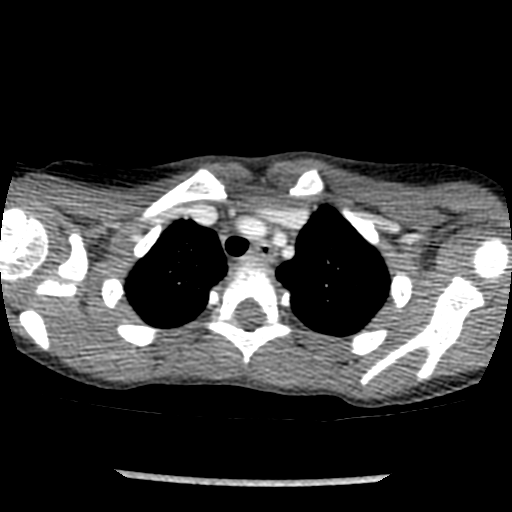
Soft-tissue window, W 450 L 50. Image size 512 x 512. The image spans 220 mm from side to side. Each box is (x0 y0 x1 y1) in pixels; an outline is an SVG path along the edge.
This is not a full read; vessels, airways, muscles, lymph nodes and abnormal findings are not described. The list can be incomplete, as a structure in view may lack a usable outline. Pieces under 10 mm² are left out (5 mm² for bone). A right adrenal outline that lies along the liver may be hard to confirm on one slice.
CT, axial slice, 4 y, girl, with intravenous and oral contrast.
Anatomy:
Right lung: outline M178 220H191L212 230L224 249L227 268L225 274L209 288L207 302L196 316L180 325L157 327L146 322L130 303L126 282L135 265L164 231Z; about 13.8 cm² on this slice. Spinal canal: outline M246 301H253L257 303L263 312V316L260 322L252 327H244L240 325L235 319V314L238 306L242 302Z. Esophagus: outline M258 241H268L275 246L277 250V258L273 263L259 264L250 261L247 258L252 246L255 242Z; about 1.1 cm² on this slice. The left lung is at outline M322 206L337 211L375 249L389 279L387 295L379 308L359 329L346 335L324 333L305 324L292 309L290 290L276 275L278 267L294 257L300 231Z; about 17.7 cm² on this slice. Skeleton at outline M12 208L20 209L26 216H31L37 220L43 226L47 237V254L44 259L32 270L31 275L18 277L14 280L2 277L1 264L3 262L0 256L4 214L6 210Z; outline M29 309L33 310L41 318L45 326L48 339L47 348H43L37 343L20 322V315Z; outline M74 233L78 234L81 238L87 259V269L83 278L74 284L76 288L75 292L70 296L38 294L36 292L38 286L43 284L47 279L56 281L60 285L73 281L72 279L63 278L57 273V271L58 267L64 263L71 255L72 246L69 241V237Z; (102 278 122 307); outline M125 324L141 325L151 329L152 337L150 342L146 345H137L130 341H127L120 335L118 331V328Z; (133 225 161 256); outline M200 169L207 170L223 186V190L226 195L225 198L216 195H204L194 200L175 203L165 209H158L151 212L150 211V209L161 200L165 194L193 176Z; outline M242 268L254 271L259 268L265 270L263 273L276 297L277 317L275 322L289 330L285 335L269 339L259 346L247 362L243 359L242 351L231 340L209 326L221 316L220 308L224 293L239 278L238 274L246 272Z with a hole M246 297H252L261 305L268 319L274 323L272 326L258 328L254 332H245L221 321L224 318H229L236 305Z; (210 293 216 302); (283 294 287 303); outline M311 170L316 171L321 182V188L313 194L298 196L291 195L290 189L296 186L298 180L305 172Z; (343 210 377 243); outline M378 330H383L385 332V335L383 340L376 348L362 355L357 354L353 351V344L357 336L364 332H373Z; outline M456 276L470 281V284L482 295L484 301L482 305L468 312L455 341L439 357L432 372L425 378L417 375L430 354L427 347L423 345L396 358L363 384L360 381L363 376L377 362L405 345L426 328L431 322L438 298L444 292L441 288H446L452 282V278Z; (391 276 411 307); outline M492 239H498L506 247L508 251L506 265L509 267H505L503 270L504 272L500 273L496 277H484L475 271L476 268L473 260L477 249L482 246L483 243L488 242Z. Outer skin contour: outline M290 151L382 162L452 164L479 172L496 184L510 207V306L490 357L471 384L434 399L381 408L358 407L330 397L282 395L221 385L106 389L61 375L38 363L20 348L1 305L4 300L0 282V229L1 205L14 177L22 169L66 160L145 166L202 155H266Z.